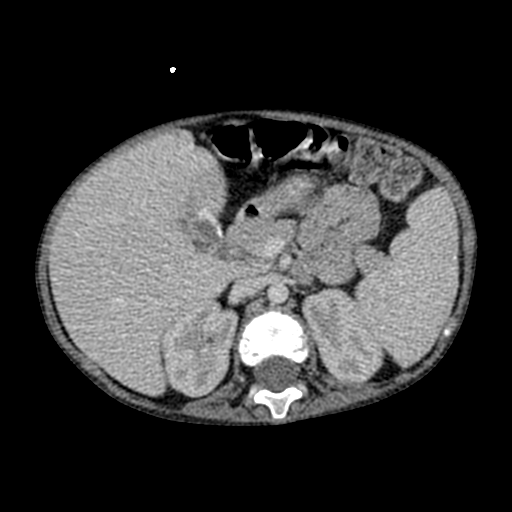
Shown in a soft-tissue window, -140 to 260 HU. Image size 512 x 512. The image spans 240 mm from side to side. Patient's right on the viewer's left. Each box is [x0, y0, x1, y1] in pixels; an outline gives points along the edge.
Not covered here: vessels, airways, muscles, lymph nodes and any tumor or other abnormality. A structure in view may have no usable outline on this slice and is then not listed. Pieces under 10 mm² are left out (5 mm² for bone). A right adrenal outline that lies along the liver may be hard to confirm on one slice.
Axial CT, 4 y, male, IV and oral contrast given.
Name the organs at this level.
Spinal canal, liver, gallbladder, spleen, stomach, pancreas, duodenum, small intestine, large intestine, right kidney and left kidney.
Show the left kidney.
Outline 325,289 340,290 353,299 379,344 382,363 366,381 348,382 337,378 328,370 319,354 316,340 303,314 302,303 306,297.
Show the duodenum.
Outline 254,197 261,202 274,219 274,222 254,232 245,240 243,243 243,248 245,251 244,257 233,258 226,247 226,230 241,206 247,200.
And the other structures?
- Spinal canal: [256, 356, 295, 390]
- Liver: outline 183,128 193,133 195,144 210,150 220,162 226,179 226,199 217,214 201,205 182,217 179,220 180,232 196,251 226,264 241,260 259,272 255,276 232,279 220,296 202,299 168,326 160,341 166,387 161,397 155,397 119,382 80,351 56,307 49,280 48,258 54,233 69,202 98,169 138,140 164,130; [224, 117, 241, 124]
- Gallbladder: outline 201,207 207,208 216,217 221,227 225,248 231,257 231,259 227,262 208,253 198,251 180,229 180,221
- Spleen: outline 436,186 447,193 455,213 457,288 449,315 430,348 412,365 403,367 385,351 360,310 356,287 368,274 381,270 389,262 392,256 388,249 393,238 409,225 405,220 408,206
- Stomach: outline 291,157 320,157 328,165 328,172 314,193 300,201 288,212 278,213 274,216 262,202 260,195 269,186 283,162
- Pancreas: [244, 218, 296, 256]; [354, 244, 389, 275]
- Small intestine: outline 341,183 367,189 376,197 379,212 377,234 352,250 355,273 346,282 331,286 314,276 311,283 300,285 290,273 295,259 292,246 299,235 300,216 317,202 322,190
- Large intestine: outline 260,117 313,122 325,127 332,136 348,133 391,144 421,163 421,179 409,188 405,200 394,203 378,191 376,183 370,186 351,183 348,180 350,169 324,155 290,155 278,164 262,167 252,174 244,171 239,163 224,160 210,145 209,138 215,129
- Right kidney: outline 208,299 219,305 221,313 233,311 236,324 228,349 225,373 207,392 192,396 168,380 162,344 166,332 178,318
- Bones: outline 270,311 289,316 301,327 302,334 300,337 303,342 299,349 302,351 304,349 307,350 307,355 301,361 294,361 279,354 271,354 253,365 246,363 242,359 239,346 246,326 254,318; outline 290,387 298,389 302,394 300,397 294,399 289,403 283,417 274,417 271,409 266,404 258,403 254,400 254,395 260,390 264,389 272,393 280,393
- Skin surface: outline 224,110 311,113 368,124 425,148 454,174 468,199 475,222 477,255 473,284 467,310 452,343 438,363 419,380 369,405 321,417 277,425 205,425 163,419 121,403 88,379 57,344 40,308 35,261 42,228 59,196 86,166 129,136 180,116